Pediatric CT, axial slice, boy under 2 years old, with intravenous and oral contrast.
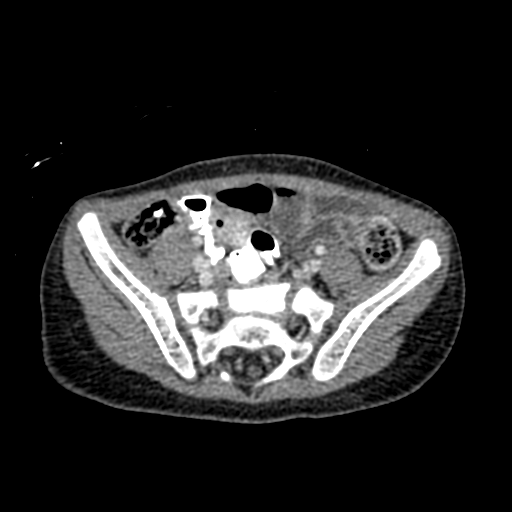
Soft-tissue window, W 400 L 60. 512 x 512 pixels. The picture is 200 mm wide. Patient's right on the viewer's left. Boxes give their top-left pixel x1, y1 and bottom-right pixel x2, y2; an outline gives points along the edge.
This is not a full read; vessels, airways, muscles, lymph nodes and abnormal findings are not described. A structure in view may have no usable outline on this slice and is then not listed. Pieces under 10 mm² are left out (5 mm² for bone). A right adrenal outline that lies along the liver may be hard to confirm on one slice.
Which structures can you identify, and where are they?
Small intestine: outline [274, 186, 295, 188, 321, 198, 354, 200, 371, 212, 360, 217, 355, 224, 353, 249, 328, 242, 315, 243, 295, 259, 284, 254, 256, 283, 223, 286, 204, 257, 202, 239, 186, 229, 186, 219, 176, 196, 210, 194, 207, 224, 211, 233, 222, 246, 238, 249, 248, 244, 250, 232, 275, 210, 278, 197]; 13.9 cm²
Large intestine: outline [169, 195, 178, 205, 182, 214, 182, 221, 147, 248, 137, 250, 131, 247, 121, 234, 121, 227, 124, 221, 148, 202]; outline [252, 182, 263, 182, 273, 189, 274, 206, 267, 216, 249, 231, 245, 244, 239, 247, 225, 245, 217, 239, 209, 221, 214, 192, 220, 188, 246, 185]; outline [375, 214, 380, 214, 389, 219, 397, 228, 402, 241, 402, 249, 397, 259, 392, 266, 384, 272, 372, 271, 366, 265, 360, 253, 357, 240, 359, 221, 364, 217]; 11.1 cm²
Bones: outline [89, 212, 95, 214, 101, 231, 117, 258, 151, 292, 165, 298, 175, 327, 191, 356, 195, 371, 192, 377, 183, 376, 168, 362, 140, 312, 96, 263, 78, 228, 78, 222]; outline [201, 291, 212, 291, 216, 296, 217, 304, 215, 306, 205, 307, 198, 316, 197, 322, 189, 323, 181, 313, 177, 300, 177, 295, 179, 293, 195, 293]; outline [250, 314, 279, 324, 289, 338, 299, 344, 309, 342, 312, 347, 310, 352, 301, 361, 290, 367, 280, 378, 266, 382, 263, 380, 282, 363, 285, 357, 285, 352, 275, 344, 253, 348, 235, 344, 227, 345, 217, 352, 213, 360, 203, 364, 198, 356, 198, 345, 191, 329, 198, 328, 206, 334, 215, 334, 223, 329, 231, 319]; outline [283, 283, 289, 284, 289, 288, 284, 297, 285, 307, 282, 311, 275, 314, 268, 314, 259, 311, 242, 313, 233, 310, 229, 306, 227, 295, 229, 289, 243, 289, 262, 286, 265, 284]; outline [303, 287, 308, 287, 320, 299, 333, 305, 331, 314, 322, 323, 321, 329, 317, 333, 315, 333, 311, 329, 311, 324, 308, 317, 303, 313, 296, 312, 292, 308, 292, 302, 295, 295]; outline [425, 239, 435, 244, 440, 257, 439, 265, 374, 318, 335, 375, 326, 380, 316, 379, 312, 370, 318, 353, 336, 332, 342, 320, 352, 309, 396, 279, 409, 265]
Skin surface: outline [262, 152, 305, 155, 336, 164, 427, 204, 450, 225, 461, 253, 465, 298, 457, 336, 436, 373, 416, 391, 391, 403, 331, 417, 262, 424, 133, 412, 90, 401, 63, 387, 48, 370, 42, 354, 39, 286, 48, 248, 67, 211, 80, 199, 95, 192, 142, 181, 192, 162]